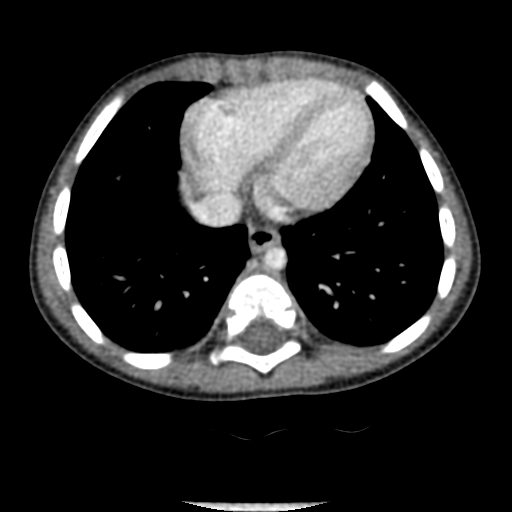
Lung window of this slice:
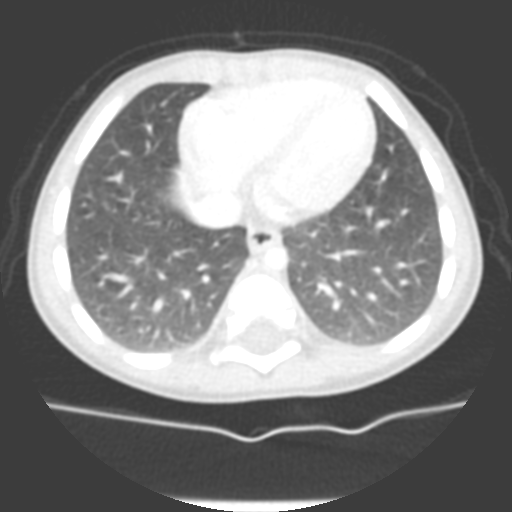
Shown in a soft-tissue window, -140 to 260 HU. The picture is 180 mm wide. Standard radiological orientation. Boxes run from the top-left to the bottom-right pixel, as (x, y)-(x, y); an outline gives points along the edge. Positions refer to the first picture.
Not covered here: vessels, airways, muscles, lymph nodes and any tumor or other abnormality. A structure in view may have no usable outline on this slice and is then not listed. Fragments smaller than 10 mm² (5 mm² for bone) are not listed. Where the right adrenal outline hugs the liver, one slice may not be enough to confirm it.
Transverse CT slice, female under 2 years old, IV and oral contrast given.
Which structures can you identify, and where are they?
| Structure | Location |
|---|---|
| Right lung | outline (160, 82) (198, 82) (209, 87) (183, 110) (177, 130) (179, 163) (173, 171) (171, 201) (199, 226) (211, 229) (242, 226) (246, 231) (249, 253) (203, 333) (185, 342) (169, 334) (161, 345) (150, 343) (133, 348) (107, 334) (83, 305) (72, 281) (66, 222) (80, 168) (103, 132) (140, 91) with a hole (111, 273) (125, 274) (132, 288) (121, 295) (126, 284) (110, 278) |
| Heart | outline (291, 78) (335, 82) (361, 98) (372, 127) (371, 148) (363, 167) (330, 204) (305, 215) (264, 219) (238, 215) (218, 207) (197, 181) (182, 147) (182, 125) (187, 113) (205, 98) |
| Spinal canal | (243, 322)-(282, 352) |
| Esophagus | (250, 228)-(274, 248) |
| Left lung | outline (371, 101) (402, 130) (417, 153) (435, 200) (441, 238) (441, 266) (431, 300) (407, 326) (381, 341) (371, 341) (368, 336) (354, 339) (351, 331) (335, 337) (310, 318) (288, 280) (290, 255) (282, 232) (331, 210) (356, 185) (370, 165) (376, 145) (376, 121) with a hole (344, 249) (356, 249) (358, 252) (338, 262) (327, 256) with a hole (322, 277) (342, 301) (336, 311) (331, 308) (330, 298) (315, 293) (316, 284) |
| Bones | (53, 189)-(69, 232); (53, 248)-(69, 289); (72, 306)-(102, 343); outline (117, 98) (120, 100) (120, 103) (115, 112) (86, 154) (79, 161) (77, 161) (76, 156) (78, 150) (88, 130) (105, 107); (126, 353)-(168, 369); outline (288, 342) (298, 344) (299, 349) (295, 353) (278, 362) (265, 372) (260, 371) (248, 363) (241, 361) (236, 361) (232, 359) (220, 359) (216, 363) (213, 363) (211, 360) (213, 354) (218, 354) (224, 349) (231, 346) (240, 348) (251, 354) (258, 356) (266, 356) (277, 351); outline (255, 275) (266, 275) (283, 288) (291, 302) (285, 309) (292, 309) (295, 313) (293, 324) (290, 327) (281, 326) (272, 318) (266, 316) (263, 308) (260, 306) (258, 313) (241, 331) (231, 334) (228, 331) (227, 320) (236, 313) (229, 307) (228, 303) (231, 295) (243, 280); outline (372, 82) (377, 83) (394, 102) (405, 120) (406, 124) (404, 127) (398, 124) (381, 105) (366, 91) (366, 88); (384, 316)-(428, 352); (421, 150)-(442, 190); (438, 259)-(455, 297); (439, 208)-(455, 245) |
| Skin surface | outline (273, 50) (316, 52) (360, 64) (389, 83) (423, 123) (447, 158) (475, 226) (479, 274) (469, 305) (449, 333) (425, 354) (381, 379) (344, 391) (235, 401) (198, 401) (149, 391) (99, 369) (78, 355) (53, 331) (41, 314) (31, 288) (29, 250) (32, 227) (40, 197) (56, 162) (95, 104) (131, 74) (182, 54) |